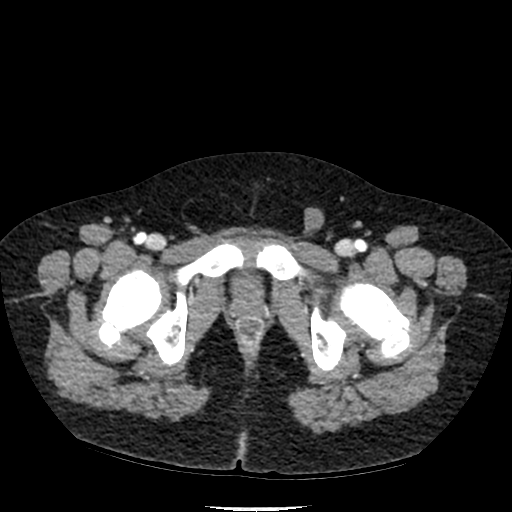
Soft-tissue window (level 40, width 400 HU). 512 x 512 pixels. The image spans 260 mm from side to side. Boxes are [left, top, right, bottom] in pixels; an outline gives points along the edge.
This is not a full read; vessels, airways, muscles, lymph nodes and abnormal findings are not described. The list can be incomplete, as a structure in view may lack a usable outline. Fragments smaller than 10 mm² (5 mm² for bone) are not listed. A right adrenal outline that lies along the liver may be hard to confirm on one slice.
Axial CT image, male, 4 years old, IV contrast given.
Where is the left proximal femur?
Outline 357,283 367,284 381,290 407,319 406,332 409,341 398,353 386,357 382,351 384,339 372,336 342,309 340,304 342,292 347,286.
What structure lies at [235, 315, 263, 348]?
Rectum.
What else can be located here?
Urinary bladder: [230, 270, 264, 307]
Prostate: [234, 308, 262, 314]
Gonad (testis): [304, 208, 324, 230]
Right proximal femur: outline 135,271 141,271 155,281 160,291 159,303 149,317 132,327 122,329 119,332 118,339 111,346 108,346 101,340 99,334 104,321 103,313 106,302 115,284 125,275
Other bones: outline 178,292 185,297 188,312 186,317 184,352 179,360 172,364 168,364 160,357 152,340 147,335 147,332 150,326 163,314 168,310 173,311 175,309; outline 222,244 233,245 241,251 243,261 240,266 237,265 231,267 218,276 207,276 201,272 197,272 193,274 185,284 182,284 178,280 179,270; [256, 245, 300, 279]; [310, 308, 345, 370]
Skin surface: outline 238,152 287,152 323,160 385,190 461,210 510,242 510,300 489,358 453,417 414,454 382,465 309,475 173,466 123,455 81,439 64,424 38,389 22,358 1,300 1,235 48,208 125,188 189,160